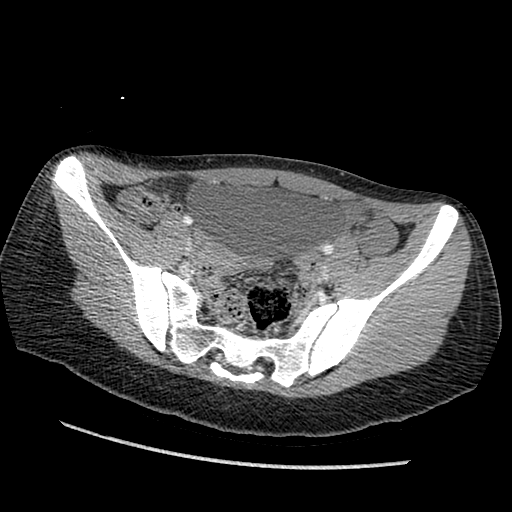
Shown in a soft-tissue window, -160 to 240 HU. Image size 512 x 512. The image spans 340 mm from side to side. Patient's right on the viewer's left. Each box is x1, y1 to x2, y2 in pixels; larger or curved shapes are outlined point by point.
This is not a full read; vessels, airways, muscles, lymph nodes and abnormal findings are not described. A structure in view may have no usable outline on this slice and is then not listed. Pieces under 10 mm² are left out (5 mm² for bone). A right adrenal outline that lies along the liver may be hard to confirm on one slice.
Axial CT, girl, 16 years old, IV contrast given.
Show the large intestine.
At x1=114 y1=185 x2=169 y2=225; x1=243 y1=283 x2=294 y2=334.
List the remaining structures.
Small intestine: outline [195, 228, 235, 254, 269, 258, 277, 262, 268, 269, 230, 274, 222, 279, 238, 288, 242, 295, 243, 320, 239, 323, 214, 322, 200, 314, 193, 271]; x1=292 y1=247 x2=322 y2=315
Urinary bladder: outline [200, 184, 282, 189, 335, 203, 343, 213, 343, 224, 328, 238, 292, 255, 260, 255, 226, 245, 198, 225, 189, 210, 187, 195, 190, 187]
Bones: outline [70, 156, 81, 164, 92, 204, 124, 253, 139, 266, 159, 267, 182, 280, 189, 278, 186, 283, 197, 295, 196, 321, 202, 326, 223, 328, 250, 340, 289, 339, 310, 312, 322, 305, 336, 305, 345, 297, 369, 299, 378, 295, 417, 257, 442, 206, 451, 206, 458, 217, 437, 255, 420, 272, 379, 302, 344, 357, 316, 374, 300, 373, 286, 387, 272, 379, 276, 364, 268, 355, 259, 355, 251, 363, 240, 366, 229, 361, 221, 348, 212, 346, 195, 360, 189, 363, 182, 361, 170, 343, 173, 339, 171, 323, 165, 332, 165, 348, 160, 350, 152, 343, 137, 321, 131, 272, 119, 250, 99, 224, 54, 180, 57, 167]; outline [213, 362, 216, 362, 224, 370, 235, 376, 259, 372, 262, 375, 262, 377, 252, 383, 247, 383, 239, 380, 232, 380, 228, 377, 222, 377, 215, 374, 211, 369, 210, 365]
Skin surface: outline [83, 144, 152, 156, 260, 154, 305, 160, 387, 186, 434, 192, 453, 198, 471, 213, 481, 230, 499, 295, 499, 332, 479, 379, 462, 395, 403, 421, 384, 423, 337, 437, 256, 437, 216, 431, 155, 413, 111, 395, 65, 368, 24, 351, 14, 338, 1, 296, 1, 245, 44, 165, 57, 153]